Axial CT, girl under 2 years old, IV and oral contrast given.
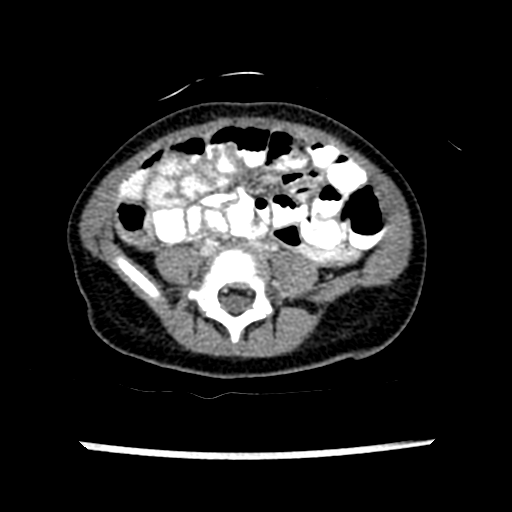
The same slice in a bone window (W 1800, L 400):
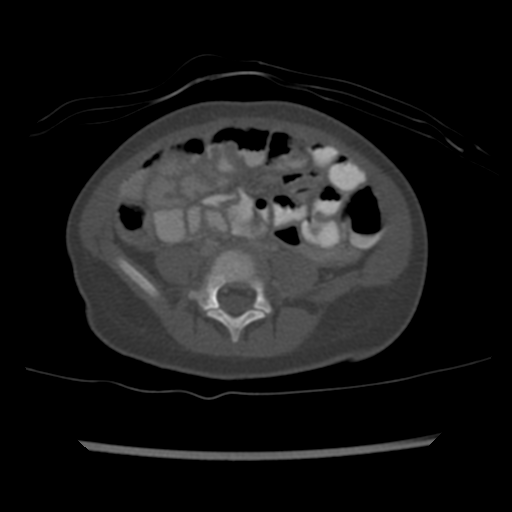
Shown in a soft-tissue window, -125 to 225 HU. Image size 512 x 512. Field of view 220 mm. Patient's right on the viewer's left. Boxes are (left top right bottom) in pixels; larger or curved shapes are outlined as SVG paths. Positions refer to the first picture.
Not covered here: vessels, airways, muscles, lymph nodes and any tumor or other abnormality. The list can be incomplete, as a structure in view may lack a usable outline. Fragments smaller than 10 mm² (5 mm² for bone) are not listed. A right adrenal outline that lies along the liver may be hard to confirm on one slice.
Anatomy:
| Label | Position |
|---|---|
| Small intestine | outline M231 125L290 130L345 151L362 168L373 187L384 216L385 236L382 241L370 249H359L345 242L315 247L304 241L300 223L291 221L258 237L211 234L165 243L160 240L139 203L116 196V188L157 150Z |
| Large intestine | (113 200 155 249); outline M293 223L300 227L302 239L314 247L330 249L339 242H346L352 247L360 250L362 255L357 261L350 265H314L295 255L268 235L271 230H279Z |
| Bones | outline M119 259L125 260L146 278L154 286L157 291V294L154 296L150 295L132 280L119 266Z; outline M226 251H239L250 257L254 270L251 276L260 280L263 284V294L271 308V311L264 317L245 325L235 342L232 341L231 334L225 325L206 315L198 301L189 297L192 291H199L205 285L206 276L210 273L216 258Z with a hole M246 280L257 292L253 308L233 318L219 306L217 291L227 282Z |
| Skin surface | outline M202 102H287L311 108L362 136L401 173L421 211L427 238V263L413 314L388 345L360 359L287 375L216 379L147 363L117 351L98 336L88 319L68 251L66 234L74 204L94 173L129 138L170 112Z |